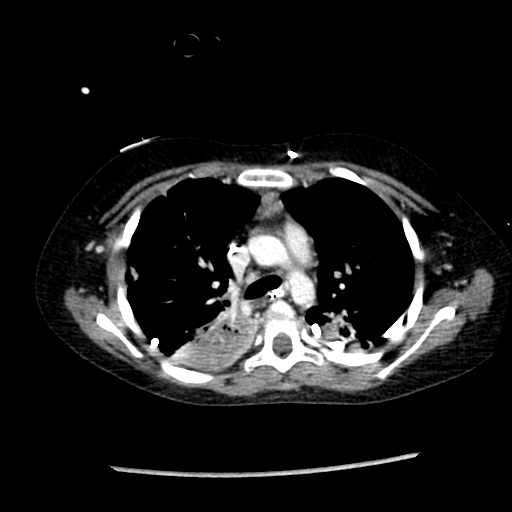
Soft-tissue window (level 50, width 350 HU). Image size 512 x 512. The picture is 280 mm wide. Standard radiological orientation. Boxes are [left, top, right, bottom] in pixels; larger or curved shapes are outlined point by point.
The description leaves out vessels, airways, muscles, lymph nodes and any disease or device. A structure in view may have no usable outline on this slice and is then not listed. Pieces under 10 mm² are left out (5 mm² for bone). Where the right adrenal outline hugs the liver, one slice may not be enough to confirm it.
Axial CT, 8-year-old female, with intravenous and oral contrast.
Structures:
Right lung at outline 204,178 226,186 238,186 256,196 259,202 250,217 233,231 225,243 225,261 231,270 227,285 220,292 218,289 222,283 218,279 209,285 216,293 203,304 213,306 218,303 221,308 208,321 191,330 185,329 183,333 187,338 166,352 157,337 151,338 146,334 130,304 128,289 138,281 140,273 128,260 128,249 140,217 151,203 160,197 167,199 168,192 185,180 with a hole 187,233 194,243 202,245 200,253 211,258 215,268 213,274 197,266 195,252 184,237. The esophagus is at [265, 287, 287, 303]. Spinal canal: [272, 333, 291, 352]. Left lung: outline 329,178 354,182 379,198 401,225 409,246 413,262 410,298 404,310 380,335 382,339 379,342 359,333 345,308 323,311 325,320 322,323 309,323 306,319 310,309 320,303 320,260 314,238 287,208 282,197 291,190 307,189 with a hole 358,260 360,269 350,277 340,280 333,277 335,269 343,269 344,261 353,266. Bones at outline 100,313 103,314 121,332 122,335 141,355 140,356 134,355 118,336 113,332 101,327 97,323 96,318; outline 120,288 123,290 124,298 129,304 133,322 139,329 138,332 134,331 126,325 123,320 117,302 118,292; [121, 211, 139, 246]; outline 166,363 174,367 179,367 202,374 207,376 209,380 201,383 184,382 164,371 163,367; [238, 169, 291, 186]; outline 283,320 287,320 290,323 295,322 295,328 298,332 299,340 302,345 320,354 323,363 320,365 313,361 300,360 284,371 280,371 269,364 250,365 249,369 246,370 244,365 245,362 258,354 264,346 264,336 267,324 272,321 280,322 with a hole 281,331 291,338 293,349 292,352 284,359 279,358 272,351 272,339; [272, 301, 293, 316]; [301, 329, 317, 345]; outline 323,350 326,352 333,352 336,354 373,354 380,352 380,355 375,362 365,363 356,366 348,366 338,361 329,360 324,354; [331, 168, 365, 183]; outline 444,307 452,307 454,309 453,317 450,319 444,318 440,320 428,332 428,334 421,343 410,354 395,365 383,377 378,376 378,374 383,369 395,362 416,343 430,326 435,315; [404, 219, 423, 258]; outline 420,288 422,306 413,325 407,328 408,310 416,292. Skin surface at outline 334,132 367,134 410,151 446,180 510,247 510,299 495,344 476,368 424,391 370,405 284,403 206,407 165,399 136,388 83,359 50,329 38,307 35,290 36,269 44,244 78,190 123,148 153,137 272,143.